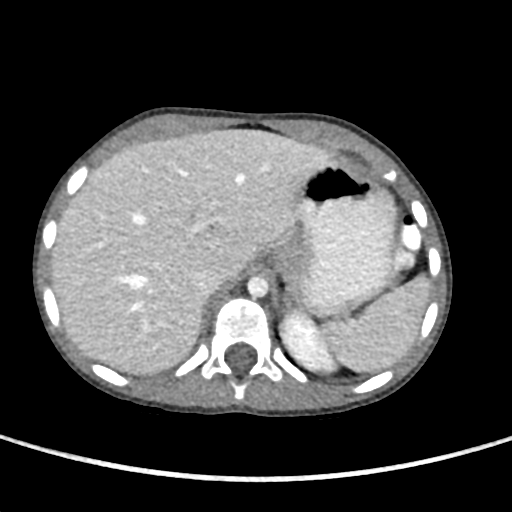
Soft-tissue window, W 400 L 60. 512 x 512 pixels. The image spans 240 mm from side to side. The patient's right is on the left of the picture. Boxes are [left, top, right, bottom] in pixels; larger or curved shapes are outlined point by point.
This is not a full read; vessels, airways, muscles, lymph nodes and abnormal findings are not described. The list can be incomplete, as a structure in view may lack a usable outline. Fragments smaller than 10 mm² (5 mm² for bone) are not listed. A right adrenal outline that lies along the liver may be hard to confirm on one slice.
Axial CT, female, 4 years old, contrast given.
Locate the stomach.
Outline 335,161 348,164 389,189 395,197 396,213 390,270 384,289 346,313 326,317 305,311 296,301 299,250 296,210 300,191 308,176.
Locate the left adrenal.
At [284, 297, 289, 307].
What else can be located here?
Vertebral canal: outline 236,346 244,346 250,348 253,352 253,362 246,369 238,369 232,366 228,361 228,354 230,350
Esophagus: outline 292,239 295,239 297,244 294,273 285,272 270,267 264,261 265,255 279,245
Liver: outline 238,128 277,134 318,148 332,158 305,176 288,226 260,244 237,274 227,276 216,270 201,270 193,276 191,288 202,302 199,332 193,346 179,362 158,373 133,375 83,352 65,330 52,277 53,252 60,223 78,191 105,161 125,149 183,134
Spleen: outline 422,271 427,277 428,295 417,334 408,350 391,365 370,371 353,371 341,364 322,327 358,318 381,296 405,285
Large bowel: outline 401,206 412,215 417,223 420,233 420,246 415,261 410,269 400,277 392,279 392,266 397,237 398,208
Left kidney: outline 287,311 296,311 304,314 318,327 337,363 337,369 335,371 327,374 312,371 290,355 282,342 279,332 280,318
Bone: [43, 221, 56, 248]; [44, 288, 59, 325]; [67, 167, 87, 194]; [92, 365, 127, 385]; [176, 344, 208, 376]; outline 240,298 249,300 263,310 270,342 269,360 281,372 281,378 278,380 272,379 263,372 250,373 257,363 258,356 257,350 245,341 236,341 225,349 223,360 230,370 228,374 217,371 209,378 202,374 202,368 212,354 212,340 216,334 217,316 225,304; [232, 384, 245, 399]; outline 277,348 280,350 283,356 305,376 305,381 302,382 296,379 274,359 274,351; [354, 371, 391, 392]; [412, 201, 426, 226]; [421, 303, 437, 337]; [429, 248, 440, 275]
Body surface (skin): outline 175,106 334,116 370,133 405,164 427,194 443,227 451,261 451,300 445,324 431,353 401,387 367,405 328,415 206,415 166,411 119,399 98,389 68,365 43,325 33,290 32,252 44,205 68,167 103,135 141,112